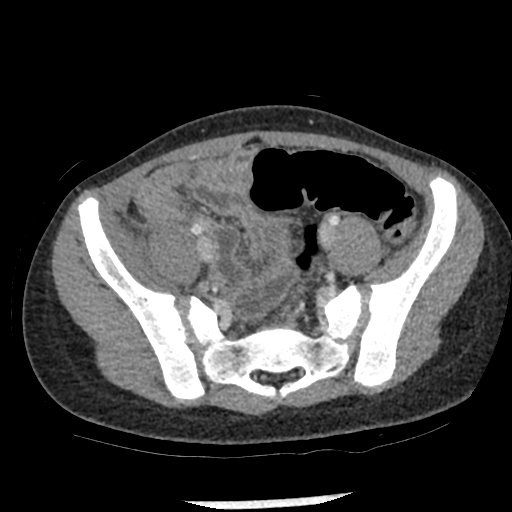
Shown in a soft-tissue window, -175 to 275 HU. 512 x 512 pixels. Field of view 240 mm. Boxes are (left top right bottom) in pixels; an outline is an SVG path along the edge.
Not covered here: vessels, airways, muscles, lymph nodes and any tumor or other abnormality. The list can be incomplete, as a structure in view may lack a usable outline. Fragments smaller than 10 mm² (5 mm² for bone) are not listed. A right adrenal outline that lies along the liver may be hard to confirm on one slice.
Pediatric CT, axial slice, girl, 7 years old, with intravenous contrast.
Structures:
- Small intestine: outline M246 148L253 150L247 163L244 205L251 214L260 217L294 215L290 259L297 275L296 283L283 301L251 323L237 319L213 274L215 247L207 229L221 222L220 216L201 202L190 199L183 208L185 221L182 225L152 226L142 220L133 201L137 182L158 167L180 161L217 158Z; 29.9 cm²
- Large intestine: outline M263 146L338 149L374 161L412 190L418 205L415 228L401 247L392 249L373 221L362 215L335 210L313 212L306 208L277 215L253 213L246 204L250 163L255 151Z; (292 221 320 275); 26.4 cm²
- Bones: outline M88 198L97 202L103 232L129 274L145 288L173 297L185 332V343L193 355L203 389L201 395L184 399L170 391L154 349L137 318L94 265L85 243L78 210Z; outline M350 286L359 293L360 313L351 332L345 338L335 340L347 347V360L335 374L282 394V388L299 380L305 370L298 365L284 371L256 368L250 372V378L274 390L272 395H261L233 383L216 381L206 372L203 357L209 345L198 339L188 318L192 298L215 313L219 331L225 340L235 342L273 329L292 330L317 340L327 334L326 304Z; outline M437 178L450 183L455 190L456 221L451 242L419 289L407 313L395 347V366L391 376L377 385H365L354 375L362 335L370 319L372 286L398 278L417 257L432 222L434 197L430 184Z
- Skin surface: outline M260 105L306 106L345 117L448 162L487 195L510 226V302L475 385L453 407L412 423L322 439L259 445H197L149 439L96 425L68 412L48 394L37 378L26 351L21 320L22 295L30 262L57 208L84 179L169 130L217 112Z